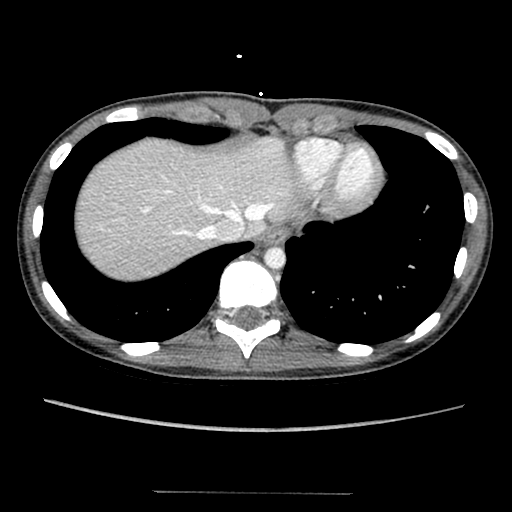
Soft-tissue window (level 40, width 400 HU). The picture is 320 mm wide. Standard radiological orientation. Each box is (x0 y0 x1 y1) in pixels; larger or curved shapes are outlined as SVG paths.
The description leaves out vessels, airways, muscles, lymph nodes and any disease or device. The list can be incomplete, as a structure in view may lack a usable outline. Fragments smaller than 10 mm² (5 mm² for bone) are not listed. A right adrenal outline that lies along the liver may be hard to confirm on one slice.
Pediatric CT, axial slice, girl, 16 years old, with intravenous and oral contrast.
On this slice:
Right lung: outline M149 118L219 128L226 133L219 139L204 143H191L171 135L146 134L100 157L83 176L73 200L71 229L79 255L100 276L112 282L139 284L168 274L215 248L243 242L251 246L223 266L215 295L195 324L158 341H123L99 333L79 321L48 280L40 245L44 207L56 171L79 142L101 126Z; 64.4 cm²
Liver: outline M264 137H276L283 143L287 186L295 201L305 209L303 219L293 222L268 220L255 237L208 247L159 273L138 279L108 275L82 250L75 227L78 196L92 170L109 155L147 138L203 152H227Z; 88.9 cm²
Spinal canal: (234 306 260 328)
Esophagus: (263 226 289 245); 1.4 cm²
Left lung: outline M360 126L392 128L430 144L453 167L463 203L459 246L451 278L441 300L412 329L375 343L333 341L305 329L294 318L280 290L288 261L286 243L291 238L307 235L306 228L310 224L334 226L362 214L374 205L393 175L384 166L374 146L358 130Z; 96.2 cm²
Heart: outline M323 132H342L364 141L377 156L383 171L374 197L358 211L336 218L322 215L306 205L293 191L289 178V153L294 143L305 136Z; 25.2 cm²
Bones: (32 206 43 236); outline M44 282L50 286L63 305L68 319L62 317L46 299L42 289V284Z; outline M65 143H68L71 146L69 152L56 168H51L50 158L53 153L62 144Z; (106 108 137 121); (122 342 158 356); outline M217 319H220L228 324L234 325L245 331H249L262 326L270 320H278L279 329L275 333L268 335L260 340L252 348L249 356L245 357L241 348L233 338L218 331L215 325V321Z; (220 261 276 308); (338 343 372 356); outline M434 313L439 314V319L437 323L418 338L411 341H406L415 333L416 328Z; outline M427 132L437 134L446 140L456 151V157L450 158L436 148L426 137Z; (454 248 466 277); (464 193 477 222)
Skin surface: outline M195 90L271 98H339L372 102L419 116L450 136L478 170L493 216L491 252L485 273L470 303L450 329L419 354L381 371L334 379L288 381L178 379L153 375L93 357L68 343L52 329L30 300L18 260V210L32 170L64 131L96 110L131 98Z